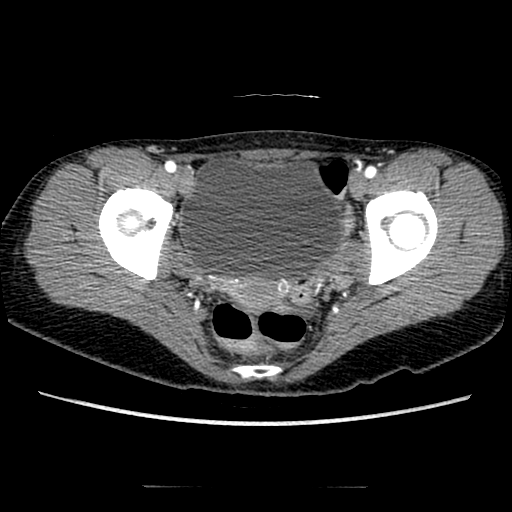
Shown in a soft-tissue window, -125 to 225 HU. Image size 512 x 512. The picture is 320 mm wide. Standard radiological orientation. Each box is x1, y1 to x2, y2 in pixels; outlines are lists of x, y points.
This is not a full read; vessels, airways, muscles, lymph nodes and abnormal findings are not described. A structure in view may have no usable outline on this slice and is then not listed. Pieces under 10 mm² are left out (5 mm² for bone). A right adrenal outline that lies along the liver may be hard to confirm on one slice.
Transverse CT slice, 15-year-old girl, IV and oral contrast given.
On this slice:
| Structure | Location |
|---|---|
| Large intestine | x1=288 y1=279 x2=316 y2=305; x1=319 y1=157 x2=349 y2=198; x1=345 y1=201 x2=354 y2=237 |
| Urinary bladder | outline [219, 158, 260, 164, 312, 162, 316, 165, 323, 184, 341, 204, 343, 238, 311, 275, 302, 278, 246, 276, 224, 279, 206, 275, 192, 265, 181, 240, 181, 209, 199, 170, 205, 163] |
| Rectum | outline [221, 301, 230, 301, 245, 307, 271, 308, 300, 314, 308, 324, 305, 338, 292, 353, 273, 351, 263, 357, 247, 357, 227, 351, 218, 344, 210, 326, 211, 307] |
| Uterus and cervix | outline [175, 238, 186, 262, 196, 273, 205, 278, 225, 282, 239, 282, 252, 278, 289, 281, 290, 283, 285, 293, 285, 300, 289, 307, 281, 308, 265, 304, 252, 305, 241, 303, 214, 287, 195, 283, 176, 275, 172, 272, 168, 263, 169, 249] |
| Right proximal femur | x1=120 y1=215 x2=138 y2=230 |
| Left proximal femur | x1=390 y1=215 x2=424 y2=247 |
| Other bones | outline [127, 188, 150, 190, 171, 205, 171, 218, 161, 244, 157, 272, 152, 279, 146, 279, 120, 265, 111, 256, 100, 233, 99, 220, 105, 203, 114, 193] with a hole [126, 214, 132, 214, 138, 219, 139, 226, 136, 230, 125, 231, 119, 226, 119, 220]; x1=236 y1=366 x2=279 y2=376; outline [401, 190, 420, 192, 425, 196, 437, 221, 435, 239, 426, 256, 413, 267, 382, 283, 374, 284, 369, 281, 372, 254, 366, 207, 370, 201, 383, 194] with a hole [400, 214, 415, 215, 425, 226, 424, 239, 414, 248, 399, 246, 389, 234, 391, 223] |
| Outer skin contour | outline [249, 130, 302, 130, 353, 138, 430, 142, 468, 154, 488, 166, 499, 181, 510, 214, 510, 297, 495, 334, 464, 356, 430, 371, 398, 373, 376, 383, 332, 395, 260, 398, 178, 389, 146, 381, 66, 351, 14, 325, 1, 297, 1, 220, 38, 171, 66, 154, 115, 140, 194, 138] |